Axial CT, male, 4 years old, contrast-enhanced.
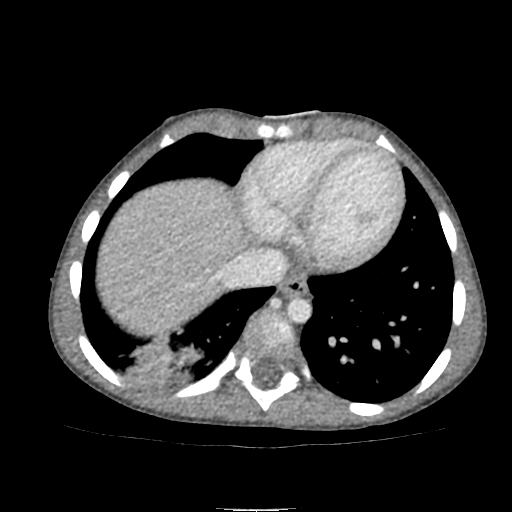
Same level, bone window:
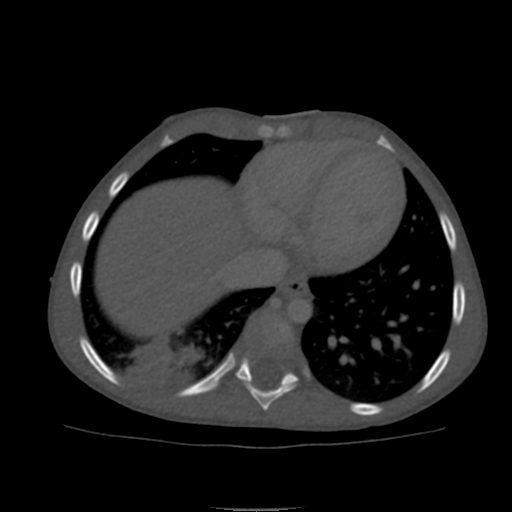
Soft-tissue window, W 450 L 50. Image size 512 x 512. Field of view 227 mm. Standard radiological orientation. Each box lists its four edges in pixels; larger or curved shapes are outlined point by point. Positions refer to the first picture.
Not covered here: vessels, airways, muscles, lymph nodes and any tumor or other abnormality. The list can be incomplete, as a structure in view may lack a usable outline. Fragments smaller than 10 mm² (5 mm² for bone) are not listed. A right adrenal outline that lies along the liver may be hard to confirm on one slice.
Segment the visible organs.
[{"structure": "vertebral canal", "location": ["left=251, top=358, right=279, bottom=385"]},
{"structure": "right lung", "location": ["outline (194, 132) (225, 138) (257, 139) (262, 141) (263, 147) (233, 185) (199, 177) (165, 181) (138, 191) (114, 214) (97, 254) (95, 283) (98, 296) (116, 323) (133, 335) (149, 339) (133, 351) (135, 359) (132, 365) (124, 371) (117, 370) (97, 353) (84, 330) (80, 287) (86, 247) (104, 211) (131, 175) (156, 152)", "outline (263, 286) (273, 286) (275, 291) (264, 305) (248, 318) (239, 339) (220, 363) (204, 377) (194, 379) (187, 366) (198, 360) (201, 355) (192, 345) (177, 349) (172, 334) (174, 332) (179, 334) (185, 323) (224, 293)"], "area": "area 25.9 cm²"},
{"structure": "left lung", "location": ["outline (404, 168) (429, 197) (451, 255) (451, 325) (443, 348) (410, 389) (379, 403) (351, 401) (316, 380) (300, 347) (302, 329) (314, 309) (314, 296) (308, 279) (353, 270) (386, 247) (406, 205)"], "area": "area 40.2 cm²"},
{"structure": "heart", "location": ["outline (336, 137) (371, 142) (393, 157) (403, 187) (402, 205) (393, 231) (372, 256) (344, 269) (313, 272) (256, 247) (242, 222) (239, 186) (246, 167) (266, 148) (288, 141)"], "area": "area 35.6 cm²"},
{"structure": "esophagus", "location": ["left=280, top=276, right=307, bottom=297"], "area": "area 1.0 cm²"},
{"structure": "liver", "location": ["outline (190, 179) (216, 181) (235, 192) (239, 221) (248, 246) (227, 259) (208, 279) (226, 287) (210, 303) (165, 331) (148, 335) (136, 333) (111, 315) (98, 289) (97, 266) (104, 236) (120, 208) (136, 193) (158, 184)"], "area": "area 33.6 cm²"},
{"structure": "bone", "location": ["left=69, top=261, right=81, bottom=297", "outline (80, 336) (83, 336) (88, 341) (99, 358) (117, 376) (120, 385) (112, 383) (106, 379) (89, 362) (80, 347)", "left=81, top=211, right=99, bottom=241", "left=108, top=172, right=128, bottom=197", "left=162, top=135, right=172, bottom=145", "outline (230, 352) (232, 352) (234, 355) (235, 365) (219, 379) (219, 382) (215, 388) (191, 396) (179, 397) (177, 395) (184, 388) (202, 380) (213, 372) (227, 358)", "outline (244, 357) (246, 357) (250, 363) (250, 373) (252, 376) (251, 383) (256, 388) (262, 391) (275, 389) (280, 384) (283, 376) (288, 372) (291, 372) (298, 378) (295, 387) (275, 399) (269, 405) (269, 407) (266, 410) (264, 410) (252, 396) (243, 382) (235, 374) (239, 369) (240, 363)", "left=258, top=126, right=291, bottom=137", "left=274, top=322, right=289, bottom=337", "left=350, top=403, right=382, bottom=415", "left=376, top=138, right=394, bottom=152", "outline (446, 349) (450, 351) (450, 358) (447, 365) (438, 377) (428, 387) (417, 393) (416, 391) (421, 385) (422, 380) (440, 354)", "left=439, top=213, right=455, bottom=251", "left=453, top=281, right=466, bottom=324"]},
{"structure": "body surface (skin)", "location": ["outline (202, 109) (228, 109) (256, 115) (310, 111) (351, 113) (385, 126) (404, 142) (436, 181) (453, 209) (483, 295) (486, 314) (484, 344) (477, 362) (458, 385) (426, 407) (395, 421) (342, 431) (299, 431) (198, 424) (157, 417) (106, 396) (68, 367) (51, 336) (49, 300) (54, 271) (78, 213) (107, 174) (156, 128) (174, 116)"]}]